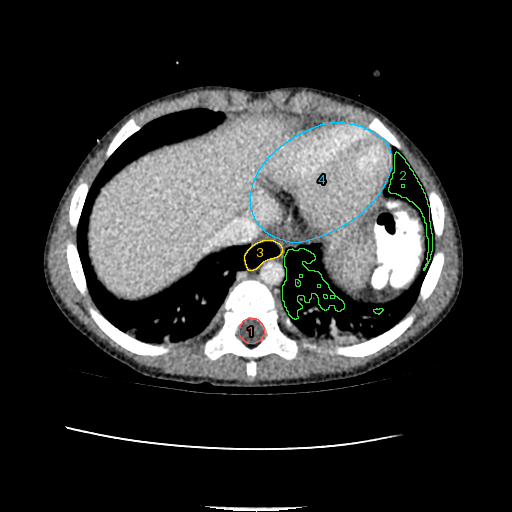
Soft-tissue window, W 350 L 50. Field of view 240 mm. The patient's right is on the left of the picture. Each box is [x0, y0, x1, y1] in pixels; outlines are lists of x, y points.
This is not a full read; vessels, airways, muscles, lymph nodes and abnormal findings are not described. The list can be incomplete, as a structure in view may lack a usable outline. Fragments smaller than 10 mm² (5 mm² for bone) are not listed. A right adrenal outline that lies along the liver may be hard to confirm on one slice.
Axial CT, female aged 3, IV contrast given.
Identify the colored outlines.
1: spinal canal
2: left lung
3: esophagus
4: heart
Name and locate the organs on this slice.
- Spinal canal: [239, 318, 264, 343]
- Right lung: outline 188,110 208,110 220,114 221,118 215,124 197,133 154,145 123,164 97,188 87,214 85,227 85,255 91,269 91,272 87,274 79,251 78,232 87,198 98,175 110,157 147,124 163,116; outline 234,247 243,249 242,267 232,274 230,269 221,273 223,278 228,276 231,281 224,286 227,291 204,327 193,334 184,333 180,328 158,336 145,325 121,329 96,304 88,284 92,275 108,295 109,302 145,302 169,292 193,274 205,260 219,264 218,257 with a hole 196,290 201,295 205,293 208,301 200,308 193,300 193,292 with a hole 180,301 184,303 183,309 188,314 188,325 178,323 172,326 170,322 175,306
- Left lung: outline 292,248 294,250 304,248 314,254 315,259 310,263 304,261 302,263 309,270 318,271 321,274 329,288 343,301 343,309 337,311 333,305 330,305 326,310 322,309 318,304 317,296 312,293 309,302 305,302 302,295 297,297 297,300 302,305 302,308 297,311 298,318 294,319 288,314 282,300 282,285 286,279 284,256 287,250; [373, 308, 383, 314]; outline 396,151 405,159 413,171 425,193 429,206 429,220 432,233 432,251 430,259 424,270 423,268 427,262 426,258 428,251 428,239 426,236 426,224 424,222 424,218 420,210 411,201 405,197 401,197 388,191 390,179 394,171 394,154
- Heart: outline 329,122 362,126 386,142 391,153 391,167 383,188 360,215 319,237 289,242 268,234 257,224 250,208 250,191 258,170 268,156 285,142
- Esophagus: [244, 240, 282, 270]
- Liver: outline 253,117 281,118 293,125 293,132 264,158 255,171 247,198 251,216 234,216 201,246 203,254 200,259 159,291 140,298 124,298 109,290 98,276 89,250 90,217 101,190 125,167 150,152 203,136 230,122; outline 353,222 354,223 333,244 329,250 323,239 324,237
- Stomach: [329, 220, 374, 289]
- Large intestine: outline 387,200 402,203 418,219 423,231 423,247 417,270 404,287 400,289 385,287 377,290 371,283 377,261 374,224 377,212
- Bones: outline 70,244 74,246 81,264 85,280 85,287 83,292 81,292 76,286 69,270 67,261 67,249 68,245; outline 82,184 85,184 87,186 87,191 77,222 75,225 73,225 70,222 69,218 69,208 75,191; outline 91,310 96,312 124,334 144,344 161,347 166,351 157,355 142,355 126,349 114,341 100,328 93,318; outline 130,120 133,120 138,129 130,134 111,153 108,154 107,152 112,141 120,130; outline 248,280 256,281 271,294 273,309 277,315 277,327 285,337 295,343 297,349 292,358 287,359 277,353 244,356 228,352 212,359 205,352 206,344 216,337 224,326 224,308 230,294 239,284 with a hole 250,316 261,322 268,334 252,350 234,335 237,326; [247, 362, 255, 375]; outline 410,317 412,319 410,324 401,334 387,345 373,353 364,356 349,356 338,352 339,348 350,347 375,338 389,331; [369, 119, 399, 146]; outline 439,253 443,256 443,264 440,275 431,293 424,298 421,293 422,284 434,257; [430, 193, 444, 234]
- Skin surface: outline 208,86 249,90 285,87 324,90 365,104 405,135 441,185 461,239 463,267 459,291 449,311 431,331 396,357 356,377 287,387 217,387 143,375 109,355 68,320 54,300 44,272 48,231 68,185 96,144 130,113 165,96